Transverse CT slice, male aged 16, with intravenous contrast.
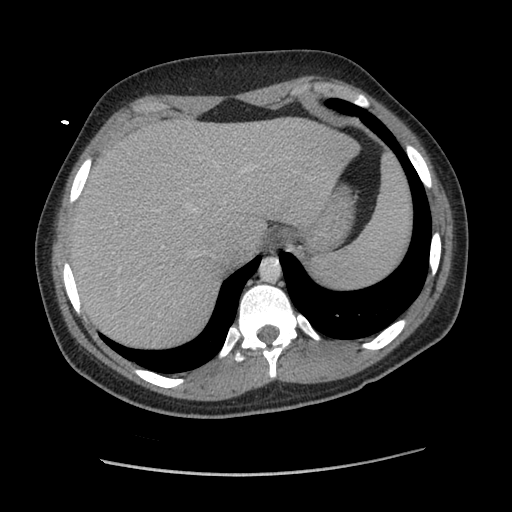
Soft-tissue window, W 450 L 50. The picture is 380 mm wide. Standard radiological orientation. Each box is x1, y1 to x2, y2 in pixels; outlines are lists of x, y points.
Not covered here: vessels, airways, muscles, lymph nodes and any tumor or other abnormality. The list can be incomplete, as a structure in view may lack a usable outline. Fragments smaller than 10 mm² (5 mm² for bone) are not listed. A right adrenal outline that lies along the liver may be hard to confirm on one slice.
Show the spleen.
Outline [385, 152, 395, 157, 409, 192, 409, 240, 396, 264, 381, 278, 359, 288, 335, 287, 316, 274, 312, 268, 312, 258, 346, 248, 369, 224, 378, 203, 382, 155].
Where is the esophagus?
At x1=266 y1=227 x2=294 y2=248.
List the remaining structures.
Liver: outline [284, 118, 317, 122, 341, 132, 358, 144, 355, 153, 337, 173, 313, 219, 302, 227, 270, 219, 257, 252, 223, 275, 205, 323, 187, 341, 149, 349, 127, 345, 101, 330, 89, 317, 82, 300, 73, 264, 72, 239, 80, 198, 104, 151, 123, 136, 164, 121, 239, 124]
Right lung: outline [255, 258, 258, 259, 259, 264, 241, 289, 235, 316, 227, 328, 223, 344, 204, 363, 184, 371, 172, 373, 156, 371, 128, 359, 107, 343, 110, 340, 133, 350, 171, 350, 191, 342, 201, 334, 210, 321, 224, 281]
Vertebral canal: x1=258 y1=326 x2=278 y2=342
Left lung: outline [331, 98, 362, 108, 392, 134, 419, 178, 431, 218, 427, 272, 417, 296, 381, 329, 352, 339, 331, 337, 319, 331, 298, 309, 288, 292, 280, 257, 287, 252, 292, 255, 309, 278, 325, 290, 354, 292, 369, 288, 385, 280, 404, 260, 414, 231, 414, 201, 408, 176, 390, 146, 357, 115, 330, 107, 327, 101]
Stomach: outline [341, 184, 346, 185, 350, 189, 353, 199, 354, 211, 350, 228, 344, 239, 331, 251, 311, 253, 304, 246, 302, 234, 317, 219]
Bone: outline [66, 264, 69, 266, 71, 270, 76, 284, 76, 289, 78, 291, 80, 302, 78, 311, 73, 306, 66, 291, 63, 279, 63, 270]; outline [87, 160, 90, 161, 88, 176, 86, 178, 80, 194, 75, 199, 71, 200, 70, 194, 74, 178, 84, 162]; outline [137, 370, 148, 371, 166, 378, 180, 379, 182, 381, 176, 386, 166, 388, 146, 381, 138, 375, 136, 372]; outline [261, 285, 280, 290, 287, 299, 291, 313, 296, 318, 299, 315, 302, 316, 318, 338, 312, 337, 297, 322, 294, 327, 296, 336, 285, 346, 280, 343, 274, 345, 272, 342, 279, 335, 279, 328, 266, 323, 256, 331, 257, 338, 265, 344, 265, 347, 243, 347, 244, 337, 240, 332, 230, 350, 224, 356, 221, 355, 230, 329, 235, 328, 238, 332, 240, 330, 240, 306, 245, 294, 254, 287]; x1=236 y1=354 x2=242 y2=360; outline [274, 348, 281, 348, 281, 351, 275, 363, 275, 375, 271, 377, 269, 374, 269, 363, 263, 352, 265, 350, 269, 352]; x1=355 y1=95 x2=367 y2=105; outline [399, 321, 402, 321, 404, 323, 402, 329, 391, 341, 383, 347, 377, 349, 369, 349, 364, 347, 364, 344, 371, 342, 384, 330]; outline [409, 146, 413, 148, 424, 160, 430, 174, 429, 176, 431, 184, 429, 186, 425, 184, 421, 179, 408, 156, 407, 149]; x1=430 y1=234 x2=440 y2=272
Body surface (skin): outline [264, 50, 320, 50, 351, 60, 370, 74, 432, 136, 455, 173, 465, 205, 467, 267, 459, 310, 451, 327, 433, 345, 383, 377, 334, 399, 283, 411, 219, 419, 178, 417, 143, 409, 113, 396, 78, 373, 56, 342, 42, 301, 34, 257, 36, 232, 44, 204, 90, 112, 112, 86, 141, 70, 173, 60]